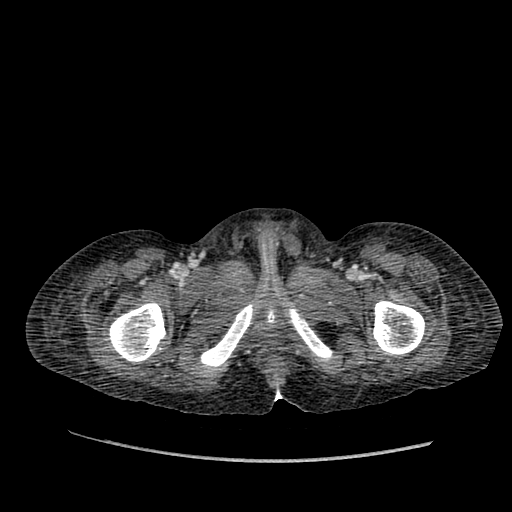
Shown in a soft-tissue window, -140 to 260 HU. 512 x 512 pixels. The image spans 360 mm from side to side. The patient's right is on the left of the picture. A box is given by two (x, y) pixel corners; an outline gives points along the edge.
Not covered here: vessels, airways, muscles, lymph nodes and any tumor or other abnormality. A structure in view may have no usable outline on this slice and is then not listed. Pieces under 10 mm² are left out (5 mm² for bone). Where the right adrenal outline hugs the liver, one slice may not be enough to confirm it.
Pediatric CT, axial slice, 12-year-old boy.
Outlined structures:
- Right proximal femur: (109, 303)-(165, 362); about 11.9 cm² on this slice
- Left proximal femur: (373, 301)-(424, 354); about 10.9 cm² on this slice
- Other bones: outline (249, 305) (252, 308) (251, 317) (249, 320) (250, 323) (243, 332) (229, 356) (217, 366) (210, 366) (205, 364) (201, 360) (202, 354) (219, 343) (236, 320) (236, 316) (245, 307); outline (292, 310) (296, 311) (298, 317) (307, 324) (307, 327) (313, 332) (315, 336) (331, 351) (329, 357) (324, 358) (317, 355) (302, 338) (291, 320) (292, 318) (290, 312)
- Outer skin contour: outline (253, 208) (293, 210) (330, 238) (338, 238) (363, 224) (399, 222) (422, 228) (443, 240) (478, 274) (499, 309) (499, 333) (485, 365) (449, 385) (420, 389) (354, 409) (316, 413) (283, 401) (259, 414) (197, 415) (110, 397) (46, 368) (31, 353) (26, 339) (26, 319) (34, 298) (50, 275) (88, 244) (128, 230) (148, 230) (175, 242) (193, 242) (227, 217)